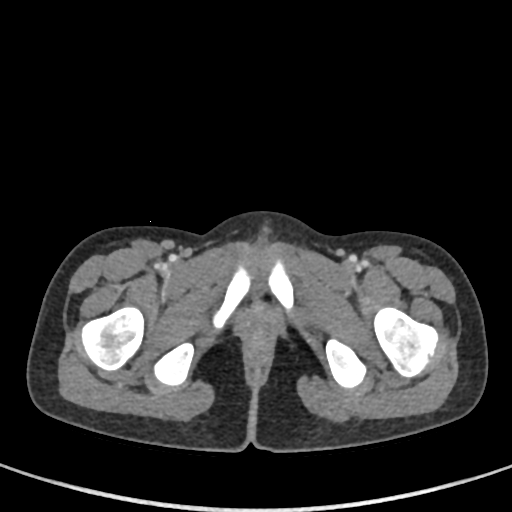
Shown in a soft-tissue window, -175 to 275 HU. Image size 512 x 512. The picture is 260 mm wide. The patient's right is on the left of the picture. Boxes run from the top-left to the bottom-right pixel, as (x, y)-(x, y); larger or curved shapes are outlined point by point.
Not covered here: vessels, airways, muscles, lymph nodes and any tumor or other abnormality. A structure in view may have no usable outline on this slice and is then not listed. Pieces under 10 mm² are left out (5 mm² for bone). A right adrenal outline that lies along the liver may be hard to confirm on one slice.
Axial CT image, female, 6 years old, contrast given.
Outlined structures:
- Rectum: (253, 325)-(265, 351)
- Right proximal femur: outline (125, 308) (134, 308) (141, 314) (142, 336) (140, 343) (133, 354) (120, 366) (115, 369) (104, 369) (89, 356) (84, 344) (83, 328) (95, 320); about 7.0 cm² on this slice
- Left proximal femur: outline (386, 307) (398, 310) (414, 321) (432, 327) (436, 332) (436, 343) (429, 360) (422, 369) (409, 377) (402, 375) (395, 368) (376, 334) (376, 315); about 7.5 cm² on this slice
- Other bones: (154, 344)-(193, 385); outline (239, 270) (243, 270) (247, 274) (249, 279) (248, 288) (223, 324) (217, 326) (214, 322) (214, 318) (224, 301) (227, 289) (233, 277); (270, 264)-(293, 307); (326, 340)-(365, 387)
- Outer skin contour: outline (252, 211) (286, 214) (329, 234) (368, 231) (411, 234) (429, 240) (449, 253) (475, 292) (485, 326) (487, 378) (475, 406) (451, 423) (400, 439) (304, 453) (274, 453) (257, 449) (215, 453) (147, 445) (69, 425) (37, 407) (30, 396) (26, 378) (30, 344) (46, 289) (63, 259) (77, 244) (96, 232) (121, 226) (202, 231)